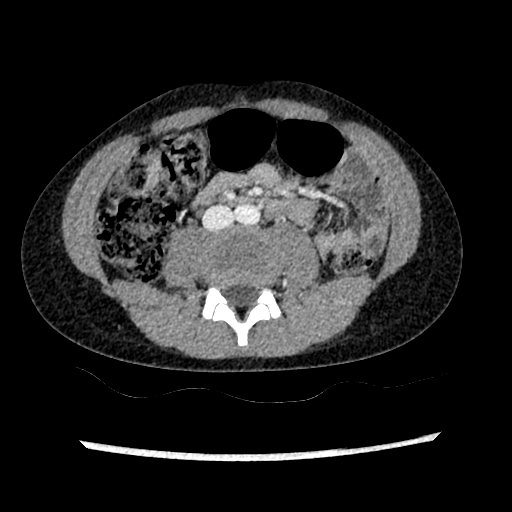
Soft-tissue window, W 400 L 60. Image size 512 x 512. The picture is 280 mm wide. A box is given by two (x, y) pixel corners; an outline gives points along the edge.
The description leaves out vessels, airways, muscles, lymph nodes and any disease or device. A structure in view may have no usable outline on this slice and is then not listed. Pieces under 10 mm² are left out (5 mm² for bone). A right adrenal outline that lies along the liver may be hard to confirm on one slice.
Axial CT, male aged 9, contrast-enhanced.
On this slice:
Small intestine: outline (263, 162) (270, 164) (286, 178) (298, 179) (300, 182) (297, 193) (300, 196) (319, 201) (317, 211) (307, 225) (297, 225) (285, 217) (275, 217) (267, 221) (263, 207) (255, 202) (243, 202) (235, 206) (214, 202) (205, 207) (199, 219) (193, 216) (188, 208) (189, 202) (217, 172) (240, 174); outline (351, 145) (367, 156) (383, 182) (390, 216) (387, 240) (377, 260) (360, 243) (346, 242) (324, 263) (314, 241) (315, 235) (327, 228) (349, 228) (356, 220) (356, 213) (353, 204) (348, 200) (305, 180) (318, 178) (336, 169) (344, 161)
Large intestine: outline (235, 105) (255, 106) (281, 117) (325, 120) (345, 136) (346, 153) (337, 166) (315, 177) (305, 177) (291, 170) (273, 146) (263, 159) (243, 171) (226, 171) (207, 159) (205, 181) (182, 207) (169, 237) (163, 275) (146, 285) (125, 279) (102, 258) (96, 240) (95, 214) (97, 208) (107, 204) (109, 180) (144, 142) (154, 144) (166, 134) (196, 127); outline (346, 244) (360, 245) (372, 257) (374, 261) (373, 264) (368, 269) (353, 275) (338, 275) (334, 273) (331, 269) (332, 259) (337, 252)
Bones: outline (211, 288) (215, 288) (226, 300) (226, 305) (234, 313) (236, 320) (240, 323) (243, 323) (247, 319) (249, 313) (258, 304) (257, 300) (264, 290) (271, 292) (280, 314) (276, 318) (271, 316) (269, 319) (258, 320) (254, 323) (247, 331) (247, 344) (239, 345) (236, 331) (227, 322) (223, 320) (215, 321) (203, 316) (202, 313) (206, 297)
Skin surface: outline (264, 80) (304, 82) (353, 102) (395, 131) (430, 166) (451, 201) (462, 244) (459, 278) (443, 312) (419, 335) (384, 353) (337, 365) (279, 371) (198, 372) (138, 365) (86, 349) (55, 330) (34, 305) (21, 264) (22, 238) (28, 217) (55, 174) (115, 121) (165, 92) (202, 82)